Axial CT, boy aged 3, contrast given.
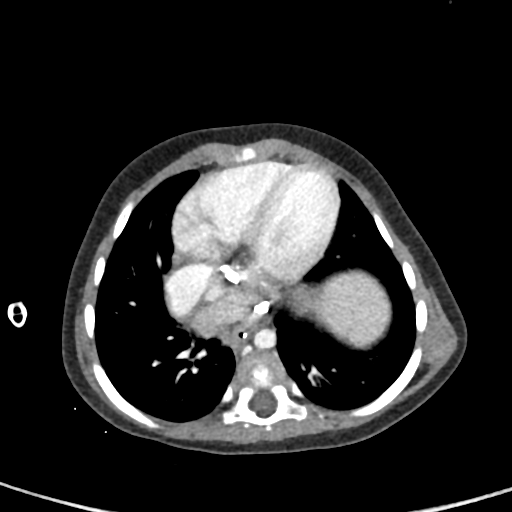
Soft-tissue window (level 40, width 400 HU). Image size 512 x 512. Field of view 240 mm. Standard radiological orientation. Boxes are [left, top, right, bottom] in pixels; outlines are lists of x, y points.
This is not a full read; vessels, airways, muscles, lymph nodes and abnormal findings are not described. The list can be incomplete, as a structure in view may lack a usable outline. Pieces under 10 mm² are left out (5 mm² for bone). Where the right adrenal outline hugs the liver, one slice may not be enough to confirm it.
Structures:
[{"structure": "spinal canal", "location": ["outline 259,391 269,392 275,398 275,409 269,415 260,415 252,407 252,400"]},
{"structure": "right lung", "location": ["outline 190,170 197,176 173,209 169,223 171,251 166,269 160,254 155,253 163,304 175,326 189,338 189,345 175,356 177,360 187,361 188,366 177,372 175,380 188,371 193,374 199,371 196,363 208,354 207,344 211,340 231,351 235,365 229,382 212,409 194,419 172,421 132,404 111,381 96,345 96,303 110,254 135,208 165,180"], "area": "37.7 cm²"},
{"structure": "left lung", "location": ["outline 340,180 346,182 362,200 399,262 413,297 416,329 413,350 398,377 374,400 348,410 318,405 302,393 280,361 274,325 275,311 284,302 298,313 310,315 337,337 357,347 372,343 386,325 389,316 387,296 366,273 340,273 315,287 305,281 323,257 332,236 340,206"], "area": "33.5 cm²"},
{"structure": "heart", "location": ["outline 267,161 313,166 333,179 338,211 320,258 304,275 293,281 257,289 225,284 191,268 179,254 172,238 174,215 182,198 214,172"], "area": "37.0 cm²"},
{"structure": "esophagus", "location": ["outline 247,322 257,327 250,340 242,346 233,345 229,339 230,332 233,328"], "area": "1.1 cm²"},
{"structure": "liver", "location": ["outline 351,271 360,271 374,278 389,301 387,328 380,339 367,347 347,343 319,322 273,300 258,301 240,321 208,338 200,336 181,320 199,304 211,303 235,292 272,290 293,284 323,285 332,277"], "area": "17.1 cm²"},
{"structure": "bones", "location": ["[84, 305, 94, 336]", "[94, 258, 104, 284]", "outline 94,365 99,366 103,370 110,383 119,395 143,416 151,421 154,424 153,426 138,421 122,411 112,402 96,378 94,372", "[113, 204, 131, 237]", "outline 280,385 285,389 288,398 292,402 299,407 302,406 305,408 305,417 302,419 296,419 294,417 280,419 271,423 269,425 269,429 266,428 267,427 265,424 260,425 245,421 226,423 224,421 224,414 234,410 238,402 240,391 244,388 250,388 253,391 247,402 248,409 259,418 268,418 276,411 278,406 278,400 272,391 272,388 274,386", "[242, 148, 254, 159]", "[253, 366, 268, 385]", "outline 417,349 419,349 421,352 417,367 413,375 398,394 378,410 364,415 356,415 354,413 355,412 373,403 394,383 403,372 413,353", "outline 375,214 379,217 387,230 393,244 392,246 390,246 387,243 378,229 375,221", "[403, 262, 415, 288]", "[416, 300, 427, 331]"]},
{"structure": "skin surface", "location": ["outline 254,123 287,123 312,128 344,142 365,157 384,178 425,241 463,317 465,348 446,381 405,417 355,443 327,449 250,455 218,455 173,447 133,435 105,420 77,392 64,365 62,320 70,274 94,212 112,181 135,158 169,138 193,130"]}]